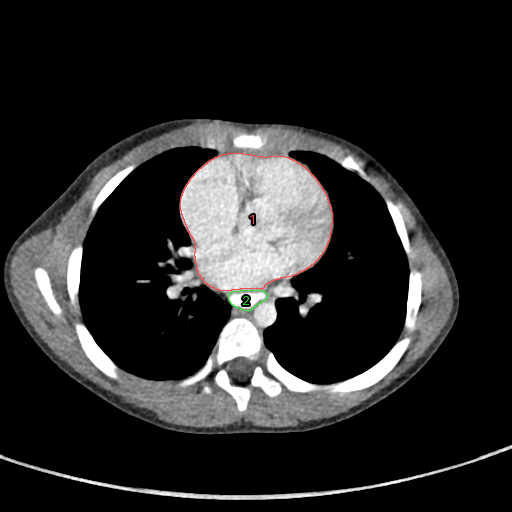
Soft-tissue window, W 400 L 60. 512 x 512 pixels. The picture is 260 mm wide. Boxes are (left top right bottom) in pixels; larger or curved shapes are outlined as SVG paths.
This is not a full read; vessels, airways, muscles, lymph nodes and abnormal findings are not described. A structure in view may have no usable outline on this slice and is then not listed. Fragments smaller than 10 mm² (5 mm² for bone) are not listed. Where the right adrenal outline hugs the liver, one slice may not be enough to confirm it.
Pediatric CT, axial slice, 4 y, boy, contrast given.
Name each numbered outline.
1: heart
2: esophagus
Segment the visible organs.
- Vertebral canal: outline M237 357L247 360L253 367L251 376L243 381H237L233 379L228 373V364Z
- Right lung: outline M182 148L208 150L211 154L187 178L179 193L177 213L189 241L176 246L166 236L169 255L155 262L156 271L167 280L165 296L178 304L176 317L186 304L193 305L197 301L200 289L224 302L229 307V314L200 366L182 377L152 379L121 367L94 338L80 302L82 258L88 231L100 207L122 181L146 162Z with a hole M146 278L155 283H135L136 279Z
- Left lung: outline M300 152L330 160L354 174L377 194L385 205L407 264L405 315L393 344L366 369L343 379L321 383L303 379L289 371L264 340L266 329L278 319V300L291 299L297 315L304 320L315 306L322 303L325 295L318 289L302 290L294 282L325 258L338 222L330 187L308 161L296 155Z with a hole M349 249L354 251L356 258L343 261L341 258Z
- Heart: outline M227 153L285 156L295 160L316 178L331 207V232L319 258L299 273L275 279L262 289L219 290L205 283L196 269L194 241L181 214L180 198L190 178L208 161Z
- Esophagus: outline M240 290H261L267 293V298L257 304L251 310H243L232 305L228 299L229 293Z
- Bone: outline M38 268L44 270L47 274L52 295L60 309V312L58 314L50 308L38 286L35 276V271Z; outline M79 247L81 248L79 282L72 301L67 287V268L71 253Z; outline M77 325L83 326L86 329L96 345L111 361L114 366V372L116 376L115 377L106 374L96 366L87 356L78 337L76 330Z; outline M130 166L132 167L131 170L96 208L93 209L94 201L106 183L117 173Z; outline M210 359L211 367L203 377L189 384H182L185 381L196 376L207 365Z; outline M222 370L226 373L229 380V384L231 386L247 389L249 391V398L245 409L241 411L239 410L238 404L233 396L217 383L215 378L217 374Z; outline M237 318L245 319L254 326L260 339L259 349L253 355V357L237 355L231 359L219 363L217 355L221 334L224 328L231 321Z; (234 135 263 148); outline M257 367L261 369L262 374L266 378L279 385L281 389L278 394L270 396L260 386L252 385L251 380L254 371Z; outline M270 354L284 370L298 379L314 386L315 388L307 391H294L289 389L284 383L269 371L267 361Z; outline M407 338L409 340L407 346L395 365L374 384L362 389L349 392L332 391V386L345 382L367 371L386 356L399 342Z; (342 157 362 172); outline M388 202L398 207L402 216L409 247L408 252L402 242L388 208Z; outline M416 272L420 274L421 280L420 303L415 314L414 325L412 328H410L406 324L408 312L407 302L410 275Z
- Body surface (skin): outline M185 118L294 124L329 132L368 151L399 180L445 251L458 289L457 312L449 332L409 380L363 411L314 430L295 433H184L153 425L111 405L66 374L33 341L1 286V264L16 239L106 149L150 126Z